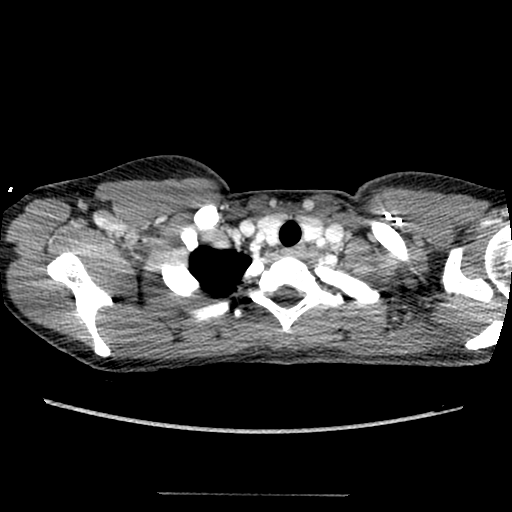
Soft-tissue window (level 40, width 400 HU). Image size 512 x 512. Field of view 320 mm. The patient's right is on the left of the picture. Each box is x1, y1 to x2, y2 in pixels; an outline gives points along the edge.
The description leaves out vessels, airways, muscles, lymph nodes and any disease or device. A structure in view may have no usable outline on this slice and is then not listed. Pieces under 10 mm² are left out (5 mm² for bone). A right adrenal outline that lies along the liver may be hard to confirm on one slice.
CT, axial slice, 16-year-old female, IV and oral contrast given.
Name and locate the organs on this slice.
- Spinal canal: x1=273 y1=286 x2=298 y2=303
- Right lung: x1=190 y1=248 x2=249 y2=295
- Esophagus: x1=280 y1=244 x2=305 y2=255
- Bones: outline [64, 252, 77, 252, 74, 255, 81, 262, 90, 279, 111, 299, 111, 305, 103, 305, 97, 309, 94, 320, 98, 335, 110, 351, 108, 355, 104, 356, 96, 353, 93, 338, 88, 328, 81, 322, 81, 318, 75, 315, 77, 313, 76, 298, 72, 290, 64, 283, 56, 281, 47, 272, 48, 265]; x1=162 y1=264 x2=198 y2=296; x1=194 y1=205 x2=218 y2=230; x1=196 y1=302 x2=227 y2=319; x1=236 y1=310 x2=241 y2=316; outline [286, 256, 293, 257, 303, 263, 322, 290, 334, 296, 339, 294, 342, 300, 342, 303, 333, 307, 324, 307, 318, 304, 308, 308, 291, 323, 288, 331, 283, 330, 280, 321, 266, 307, 255, 302, 250, 296, 251, 293, 260, 289, 259, 281, 262, 275, 260, 273, 246, 275, 247, 269, 257, 257, 264, 260, 263, 268, 268, 270, 274, 262] with a hole [284, 283, 305, 292, 305, 297, 289, 309, 281, 308, 263, 295, 265, 291, 272, 291]; outline [320, 261, 324, 262, 322, 264, 324, 266, 328, 266, 333, 270, 340, 271, 363, 282, 370, 289, 374, 290, 378, 294, 377, 300, 373, 303, 359, 305, 356, 302, 357, 299, 355, 297, 347, 294, 339, 287, 322, 280, 315, 272, 315, 269]; outline [372, 222, 384, 223, 392, 228, 400, 236, 404, 242, 407, 251, 406, 259, 403, 260, 396, 256, 393, 256, 391, 252, 374, 236, 372, 230]; outline [458, 248, 462, 249, 459, 268, 461, 272, 469, 279, 481, 278, 489, 286, 492, 290, 492, 295, 489, 301, 485, 302, 462, 293, 456, 293, 454, 291, 449, 292, 446, 290, 443, 282, 446, 262, 451, 251]; outline [494, 320, 500, 321, 500, 329, 498, 331, 496, 341, 491, 345, 485, 347, 479, 347, 476, 349, 468, 348, 466, 346, 468, 340, 479, 335]; x1=484 y1=225 x2=511 y2=296
- Skin surface: outline [156, 155, 180, 155, 197, 160, 239, 191, 351, 191, 378, 176, 400, 171, 442, 174, 496, 190, 510, 213, 511, 282, 510, 299, 491, 353, 481, 363, 460, 367, 225, 363, 146, 373, 109, 373, 61, 351, 20, 321, 1, 296, 1, 217, 15, 202, 36, 188]